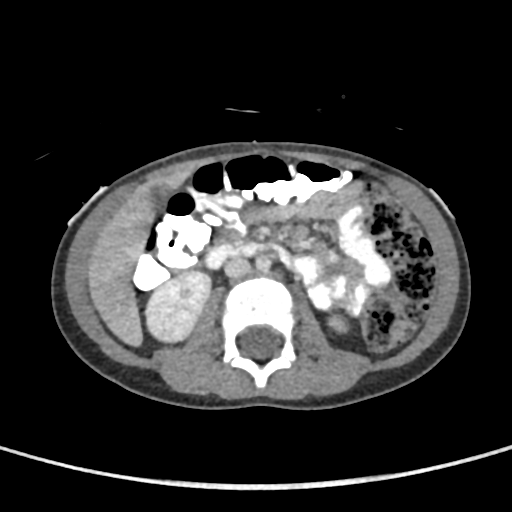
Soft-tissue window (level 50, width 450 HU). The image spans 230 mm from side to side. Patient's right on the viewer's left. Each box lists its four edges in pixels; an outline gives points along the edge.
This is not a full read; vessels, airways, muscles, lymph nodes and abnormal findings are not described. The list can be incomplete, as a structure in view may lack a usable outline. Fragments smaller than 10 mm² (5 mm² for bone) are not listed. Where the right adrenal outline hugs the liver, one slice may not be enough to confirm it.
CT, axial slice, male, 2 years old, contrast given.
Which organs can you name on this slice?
Liver, large bowel, right kidney, gallbladder, small bowel, duodenum and left kidney.
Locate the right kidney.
Outline (189, 271) (202, 272) (210, 277) (209, 295) (186, 337) (176, 342) (162, 341) (154, 337) (148, 329) (146, 306) (156, 288) (171, 278).
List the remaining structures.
- Liver: outline (180, 171) (189, 173) (176, 187) (158, 178) (145, 189) (153, 216) (143, 247) (130, 270) (141, 330) (141, 340) (135, 345) (112, 331) (94, 302) (88, 280) (90, 254) (105, 226) (136, 188) (154, 178)
- Large bowel: outline (176, 191) (189, 192) (194, 196) (197, 201) (193, 214) (195, 218) (199, 219) (202, 214) (208, 213) (217, 216) (222, 223) (212, 228) (211, 238) (195, 264) (143, 291) (134, 284) (132, 271) (146, 245) (152, 226) (163, 217) (168, 198); outline (255, 153) (272, 154) (288, 162) (298, 159) (323, 162) (349, 170) (353, 177) (336, 191) (322, 189) (302, 203) (290, 201) (286, 204) (248, 201) (237, 192) (204, 194) (195, 190) (190, 183) (192, 172) (199, 166) (227, 157); outline (365, 180) (380, 183) (403, 204) (430, 241) (437, 266) (435, 299) (417, 331) (402, 344) (381, 353) (367, 349) (360, 325) (360, 314) (368, 295) (386, 287) (391, 281) (390, 267) (375, 251) (367, 231) (369, 210) (360, 187)
- Gallbladder: left=147, top=180, right=171, bottom=210
- Small bowel: outline (355, 180) (359, 180) (359, 192) (367, 209) (365, 232) (390, 274) (386, 285) (371, 290) (365, 296) (357, 317) (342, 309) (323, 311) (316, 308) (305, 292) (302, 278) (292, 269) (296, 254) (324, 249) (342, 256) (345, 254) (336, 240) (332, 220) (292, 219) (273, 225) (252, 224) (244, 238) (229, 237) (215, 242) (216, 231) (224, 221) (210, 211) (200, 212) (196, 196) (186, 189) (188, 185) (206, 196) (237, 194) (248, 203) (302, 205) (322, 191) (335, 193)
- Duodenum: outline (230, 239) (247, 240) (260, 243) (273, 242) (279, 244) (289, 252) (292, 259) (291, 268) (288, 268) (283, 264) (278, 254) (274, 250) (262, 250) (250, 256) (230, 256) (217, 269) (208, 268) (203, 260) (205, 252) (211, 246)
- Left kidney: left=329, top=314, right=348, bottom=332
- Bone: outline (260, 277) (279, 282) (291, 297) (289, 312) (293, 323) (290, 342) (295, 356) (289, 367) (273, 371) (263, 387) (256, 385) (254, 377) (248, 371) (233, 366) (230, 360) (224, 361) (223, 326) (226, 299) (231, 290) (239, 283) with a hole (264, 323) (280, 331) (286, 337) (286, 343) (281, 355) (260, 369) (252, 361) (239, 355) (234, 338) (247, 325)
- Body surface (skin): outline (230, 143) (300, 143) (356, 152) (408, 174) (441, 198) (453, 215) (463, 240) (469, 266) (470, 295) (467, 316) (457, 340) (433, 367) (398, 389) (332, 409) (300, 411) (249, 407) (203, 410) (138, 395) (99, 374) (75, 353) (56, 321) (51, 291) (56, 252) (74, 214) (101, 188) (140, 166) (183, 150)